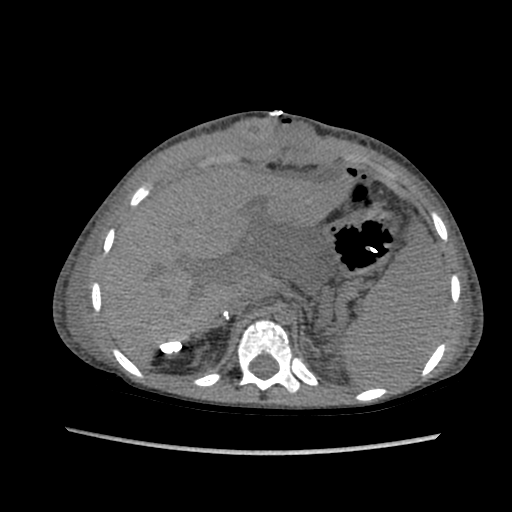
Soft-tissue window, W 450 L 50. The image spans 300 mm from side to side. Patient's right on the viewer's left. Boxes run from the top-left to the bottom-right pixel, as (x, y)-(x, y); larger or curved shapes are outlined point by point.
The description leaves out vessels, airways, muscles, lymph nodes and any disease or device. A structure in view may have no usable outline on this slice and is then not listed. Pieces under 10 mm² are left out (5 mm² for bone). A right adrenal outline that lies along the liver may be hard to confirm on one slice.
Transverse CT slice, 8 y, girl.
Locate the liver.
Outline (224, 167) (312, 182) (347, 175) (351, 182) (343, 198) (314, 223) (273, 217) (269, 212) (271, 198) (267, 194) (257, 194) (238, 208) (238, 213) (245, 218) (245, 227) (228, 249) (215, 255) (190, 250) (182, 253) (176, 261) (177, 266) (203, 282) (226, 285) (264, 275) (279, 287) (189, 335) (159, 343) (144, 371) (117, 344) (104, 317) (103, 280) (113, 245) (126, 224) (155, 193) (196, 172); area 78.2 cm².
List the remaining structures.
Vertebral canal: (250, 355)-(278, 379)
Left adrenal: outline (300, 325) (304, 327) (303, 332) (318, 347) (320, 355) (318, 355) (306, 343) (304, 346) (307, 358) (305, 358) (300, 347); area 1.0 cm²
Stomach: outline (371, 211) (390, 212) (398, 217) (401, 229) (397, 245) (390, 258) (376, 270) (358, 276) (345, 275) (336, 262) (325, 230) (338, 218); area 13.0 cm²
Spleen: outline (414, 218) (424, 225) (445, 259) (450, 283) (446, 329) (421, 368) (407, 381) (395, 386) (353, 387) (348, 383) (341, 363) (344, 334) (357, 316) (366, 294) (388, 268); area 40.3 cm²
Large bowel: (344, 165)-(377, 212); area 3.7 cm²
Bone: (92, 284)-(100, 310); (104, 230)-(113, 251); (114, 350)-(140, 376); (131, 188)-(147, 205); (195, 374)-(218, 386); outline (262, 321) (271, 322) (283, 330) (291, 355) (289, 365) (292, 365) (295, 358) (298, 359) (315, 378) (316, 384) (310, 385) (306, 383) (291, 367) (289, 371) (299, 384) (295, 391) (289, 390) (278, 382) (264, 389) (253, 382) (240, 383) (244, 373) (238, 352) (241, 341) (250, 326) with a hole (263, 348) (279, 364) (279, 371) (267, 380) (257, 378) (247, 369) (250, 360); (357, 389)-(385, 400); (423, 345)-(444, 374); (433, 214)-(447, 239); (451, 276)-(459, 301)
Body surface (skin): outline (252, 110) (273, 110) (301, 116) (370, 136) (404, 156) (437, 191) (461, 233) (483, 302) (481, 336) (470, 359) (458, 373) (410, 395) (369, 407) (326, 411) (238, 409) (190, 403) (142, 391) (120, 376) (83, 361) (62, 340) (52, 313) (56, 282) (80, 233) (112, 189) (139, 160) (165, 140) (204, 122)